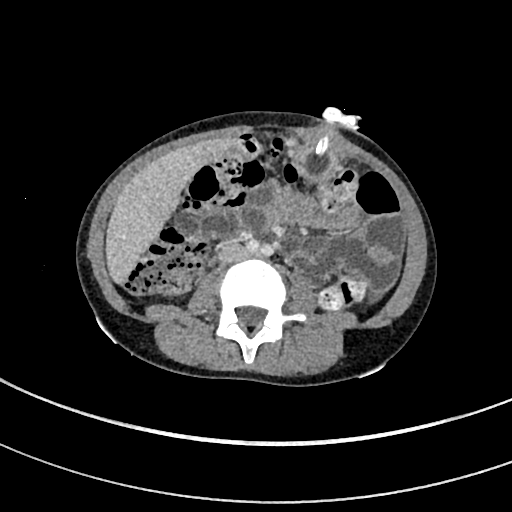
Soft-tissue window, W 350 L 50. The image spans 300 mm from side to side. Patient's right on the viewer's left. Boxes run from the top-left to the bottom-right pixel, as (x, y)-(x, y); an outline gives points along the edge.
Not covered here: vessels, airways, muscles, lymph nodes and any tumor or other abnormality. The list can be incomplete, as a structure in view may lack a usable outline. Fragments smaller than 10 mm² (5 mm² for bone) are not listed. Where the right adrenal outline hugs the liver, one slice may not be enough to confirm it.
CT, axial slice, 9-year-old female, contrast given.
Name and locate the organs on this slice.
Liver: outline (221, 137) (233, 138) (234, 145) (210, 157) (192, 172) (165, 220) (124, 277) (116, 282) (108, 268) (106, 238) (112, 211) (127, 183) (143, 167) (176, 148)
Stomach: (294, 142)-(337, 180)
Small bowel: outline (367, 170) (382, 172) (390, 180) (401, 201) (407, 230) (398, 278) (374, 303) (368, 300) (368, 279) (356, 271) (346, 270) (318, 287) (306, 283) (278, 249) (285, 230) (279, 223) (272, 229) (274, 240) (268, 244) (245, 230) (227, 239) (190, 234) (174, 221) (176, 211) (207, 216) (220, 210) (241, 210) (247, 205) (250, 192) (272, 178) (281, 186) (292, 186) (309, 193) (324, 212) (332, 214) (356, 195) (362, 174)
Large bowel: outline (167, 225) (176, 227) (189, 237) (204, 238) (209, 243) (212, 251) (203, 277) (195, 287) (178, 296) (130, 293) (123, 287) (123, 281) (158, 232); outline (244, 132) (250, 133) (266, 146) (274, 135) (279, 135) (285, 140) (285, 149) (279, 159) (265, 153) (260, 155) (266, 169) (264, 180) (247, 192) (246, 201) (240, 207) (217, 208) (207, 213) (183, 209) (182, 197) (193, 174) (205, 162) (236, 146) (237, 136); (282, 162)-(299, 183); outline (348, 166) (352, 168) (358, 175) (355, 190) (353, 194) (345, 199) (337, 208) (332, 211) (329, 211) (322, 206) (316, 196) (316, 184) (331, 180); (318, 273)-(366, 311)
Bone: outline (252, 259) (261, 260) (277, 272) (285, 290) (285, 298) (280, 308) (281, 314) (283, 316) (302, 314) (305, 318) (285, 320) (281, 324) (281, 336) (272, 342) (262, 342) (257, 347) (252, 361) (247, 363) (239, 343) (218, 335) (217, 331) (223, 308) (220, 290) (226, 274) (236, 264) with a hole (249, 304) (268, 310) (264, 326) (251, 339) (235, 323) (237, 318) (233, 311) (236, 306)
Body surface (skin): outline (253, 110) (295, 112) (317, 119) (323, 117) (327, 122) (336, 122) (369, 137) (401, 169) (427, 213) (437, 257) (431, 299) (406, 343) (382, 367) (368, 375) (322, 385) (294, 387) (174, 373) (136, 357) (112, 340) (100, 327) (86, 299) (76, 265) (76, 242) (84, 212) (102, 183) (139, 149) (176, 128) (212, 116)